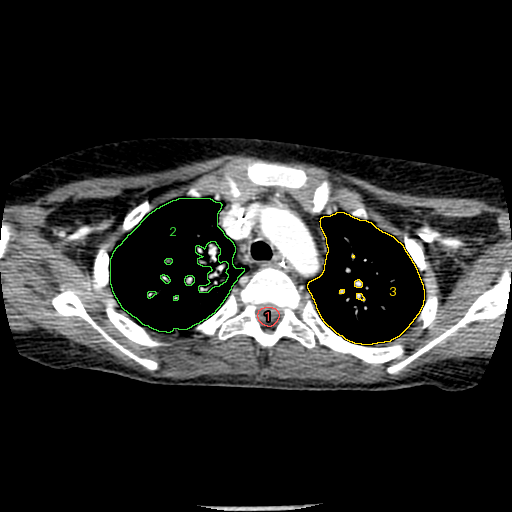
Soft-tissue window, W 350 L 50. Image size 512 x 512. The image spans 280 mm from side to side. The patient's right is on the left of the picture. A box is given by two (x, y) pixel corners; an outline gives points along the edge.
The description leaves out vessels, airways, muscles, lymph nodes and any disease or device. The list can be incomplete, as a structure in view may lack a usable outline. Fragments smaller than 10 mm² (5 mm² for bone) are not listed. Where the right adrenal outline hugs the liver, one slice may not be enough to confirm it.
CT, axial slice, 12 y, boy, IV and oral contrast given.
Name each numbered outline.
1: spinal canal
2: right lung
3: left lung
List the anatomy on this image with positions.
| Structure | Location |
|---|---|
| Spinal canal | (257, 307)-(279, 326) |
| Right lung | outline (178, 198) (210, 198) (222, 204) (217, 214) (217, 225) (235, 246) (233, 265) (244, 268) (244, 271) (214, 313) (187, 329) (174, 328) (166, 332) (142, 324) (121, 307) (110, 284) (110, 258) (115, 248) (149, 213) with a hole (211, 241) (220, 249) (218, 261) (228, 264) (225, 272) (228, 276) (218, 286) (200, 292) (198, 287) (210, 282) (207, 274) (212, 269) (197, 262) (202, 256) (195, 247) (198, 245) (204, 249) |
| Left lung | outline (336, 212) (371, 222) (393, 236) (403, 245) (417, 269) (424, 289) (423, 305) (409, 326) (390, 341) (361, 344) (345, 339) (323, 321) (307, 288) (308, 282) (322, 273) (328, 251) (320, 218) |
| Esophagus | (278, 259)-(287, 269) |
| Skeleton | (1, 226)-(9, 255); outline (67, 291) (76, 293) (75, 295) (82, 303) (85, 312) (92, 321) (112, 340) (138, 358) (147, 359) (155, 362) (156, 367) (154, 369) (150, 369) (124, 353) (81, 316) (61, 315) (54, 307) (52, 302) (55, 298); (71, 228)-(87, 237); (94, 250)-(108, 288); outline (110, 304) (112, 310) (115, 313) (121, 314) (132, 321) (143, 331) (149, 340) (155, 343) (153, 345) (138, 344) (123, 334) (110, 321) (107, 311); (124, 202)-(149, 229); outline (266, 268) (278, 270) (290, 279) (299, 295) (298, 304) (291, 311) (310, 330) (312, 328) (302, 315) (308, 302) (323, 324) (346, 342) (369, 348) (398, 345) (401, 354) (381, 363) (370, 363) (349, 351) (332, 349) (321, 342) (315, 333) (312, 347) (287, 335) (282, 335) (271, 345) (264, 345) (252, 335) (244, 333) (221, 339) (220, 324) (211, 334) (200, 327) (231, 296) (235, 299) (236, 311) (228, 320) (252, 305) (250, 301) (242, 300) (241, 292) (258, 272) with a hole (266, 301) (288, 306) (272, 335) (261, 331) (252, 305); (229, 181)-(240, 196); (248, 163)-(306, 188); (313, 183)-(327, 211); (353, 208)-(365, 216); outline (506, 270) (508, 273) (508, 291) (506, 293) (506, 303) (502, 313) (493, 318) (481, 318) (467, 322) (453, 331) (452, 334) (446, 336) (397, 371) (392, 373) (388, 371) (388, 368) (412, 356) (456, 325) (465, 316) (468, 310) (480, 296) (491, 290) (501, 281); outline (405, 238) (407, 238) (408, 240) (412, 240) (421, 248) (424, 258) (423, 261) (426, 265) (423, 269) (418, 266) (406, 248) (404, 241); (421, 296)-(437, 327) |
| Outer skin contour | outline (150, 137) (276, 140) (442, 164) (492, 177) (499, 184) (510, 211) (510, 303) (479, 378) (460, 390) (419, 386) (383, 391) (300, 391) (163, 385) (89, 369) (49, 367) (25, 356) (14, 339) (1, 301) (1, 211) (12, 185) (26, 172) (65, 154) (110, 142) |